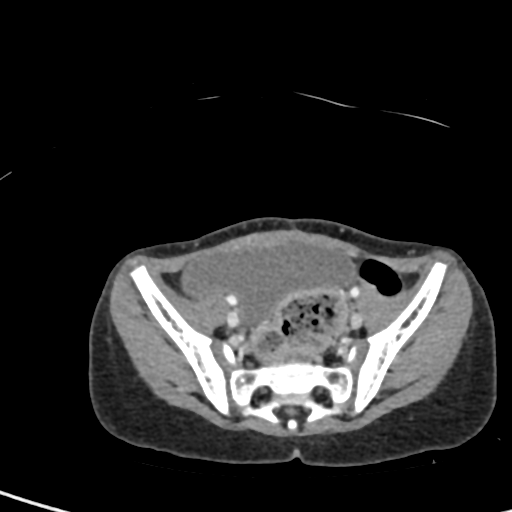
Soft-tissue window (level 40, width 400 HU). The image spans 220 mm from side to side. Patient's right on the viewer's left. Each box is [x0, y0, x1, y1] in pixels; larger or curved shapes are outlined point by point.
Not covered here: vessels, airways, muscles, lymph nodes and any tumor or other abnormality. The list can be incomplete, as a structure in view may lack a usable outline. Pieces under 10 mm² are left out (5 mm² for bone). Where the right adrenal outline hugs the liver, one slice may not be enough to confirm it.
CT, axial slice, 3-year-old boy, with contrast.
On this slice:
Urinary bladder: outline 291,239 343,254 354,268 354,279 342,289 309,288 290,293 281,299 267,319 253,325 242,322 238,299 234,295 212,291 201,297 192,297 182,289 182,273 198,256 221,248 272,245
Rectum: [251, 325, 286, 361]
Large intestine: outline 310,290 334,290 344,297 348,308 345,327 337,339 317,355 288,355 287,339 273,324 272,319 284,298; [357, 257, 404, 298]
Skeleton: outline 141,266 145,268 156,287 185,322 196,332 211,340 209,348 222,371 225,382 226,413 220,411 207,397 184,353 156,319 143,298 131,275; [223, 344, 234, 363]; outline 288,364 308,364 333,370 346,368 351,375 349,396 342,402 335,402 328,387 321,384 314,385 309,391 312,402 326,410 337,410 312,421 308,420 312,408 301,403 275,405 271,412 276,422 253,413 245,413 247,408 258,410 271,404 274,390 268,384 259,385 252,390 248,402 240,405 232,395 230,384 232,372; outline 437,262 444,264 445,269 438,292 427,315 395,354 373,397 361,410 356,411 358,378 370,348 368,338 385,329 401,314 420,290
Outer skin contour: outline 261,217 328,220 384,238 440,246 459,256 485,294 495,332 496,397 483,427 464,443 445,450 346,468 321,468 297,463 242,466 185,459 132,445 109,432 98,419 90,398 88,344 94,310 111,271 124,257 141,248 194,238